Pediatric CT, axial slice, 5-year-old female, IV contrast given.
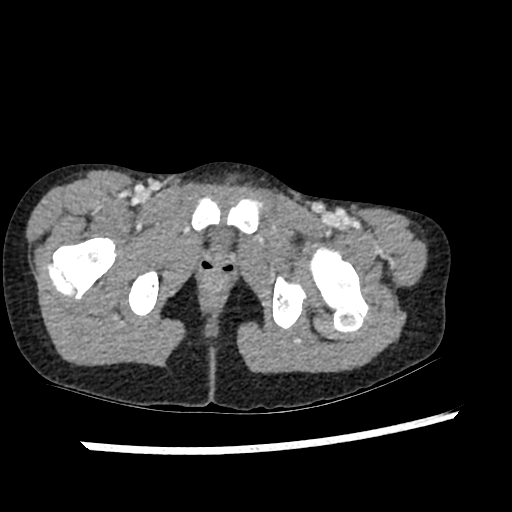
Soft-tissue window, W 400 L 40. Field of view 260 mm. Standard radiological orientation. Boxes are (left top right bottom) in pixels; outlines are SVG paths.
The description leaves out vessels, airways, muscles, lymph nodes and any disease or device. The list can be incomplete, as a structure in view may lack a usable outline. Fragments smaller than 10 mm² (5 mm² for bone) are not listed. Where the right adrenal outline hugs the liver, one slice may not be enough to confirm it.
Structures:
- Right proximal femur: outline M92 238H106L113 243L115 249L113 263L80 298L75 299L60 293L54 286L48 270V264L52 261L53 252L62 245L74 246Z; 7.3 cm²
- Rectum: outline M212 271L222 272L228 276L229 280L227 286L221 293H211L207 291L202 284V277L206 273Z; 1.3 cm²
- Urinary bladder: outline M213 225L229 226L235 230V239L229 247L218 246L210 240L208 236V231L210 227Z; 1.4 cm²
- Left proximal femur: outline M319 246L337 251L341 258L352 266L359 277V290L368 310L361 327L355 331L342 332L336 328L334 324L335 309L325 301L313 279L310 260Z; 7.9 cm²
- Other bones: outline M151 271L155 272L158 281V292L156 302L151 310L145 315H139L133 311L129 304V293L133 283L137 278Z; outline M204 198H208L217 206L220 212L219 221L216 224L210 223L201 229L197 230L192 226V216L200 201Z; outline M241 200H250L258 204V223L256 229L251 233H247L241 230L236 225L229 224L227 222L229 211L233 207H235Z; outline M278 277H281L288 284L299 285L305 294V297L302 300L300 314L297 319L287 328H283L278 325L273 317L272 302L274 286Z
- Skin surface: outline M215 162L259 168L309 195L395 206L434 221L447 239L450 269L443 333L433 353L416 365L353 395L300 409L237 411L220 407H134L64 389L38 373L16 342L1 298V239L29 188L46 174L76 164H111L146 172L170 173Z